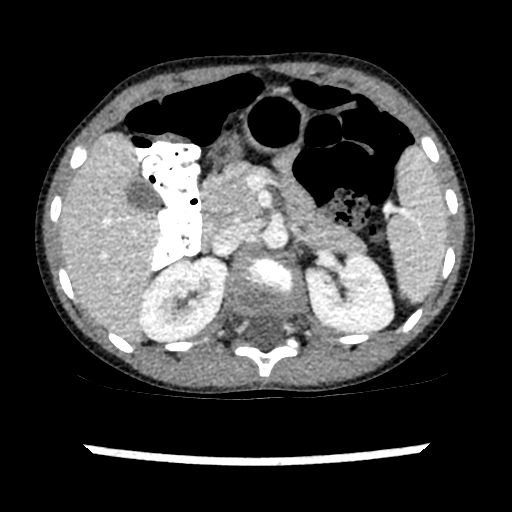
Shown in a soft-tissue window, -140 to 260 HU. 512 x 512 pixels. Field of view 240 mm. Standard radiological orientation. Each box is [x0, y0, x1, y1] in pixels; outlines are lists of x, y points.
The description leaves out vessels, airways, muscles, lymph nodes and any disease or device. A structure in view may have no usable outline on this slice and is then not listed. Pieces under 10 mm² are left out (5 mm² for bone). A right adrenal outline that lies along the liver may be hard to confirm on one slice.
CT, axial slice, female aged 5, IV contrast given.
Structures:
| Label | Position |
|---|---|
| Liver | outline 106,132 123,134 134,151 137,175 124,185 122,195 126,205 138,212 152,214 155,219 149,276 139,295 136,310 137,325 143,337 139,344 124,339 88,313 70,280 61,247 61,214 66,194 94,143 |
| Large intestine | outline 241,71 258,75 267,87 241,111 234,125 202,154 203,169 198,179 202,220 199,251 193,257 178,259 153,273 158,230 156,213 164,203 156,188 138,171 136,151 122,117 146,100; outline 293,78 355,88 403,120 416,135 418,142 407,145 400,152 395,165 393,191 380,205 385,236 382,242 370,243 355,231 323,216 309,193 293,177 291,164 302,146 308,120 304,108 286,88 286,82 |
| Gallbladder | [124, 177, 161, 212] |
| Right kidney | outline 207,255 223,261 227,266 216,317 191,337 168,343 154,341 145,334 139,320 144,290 168,266 186,259 193,262 |
| Duodenum | outline 204,210 228,218 239,220 237,223 229,224 217,231 213,237 211,244 212,249 209,253 204,253 201,249 204,229 |
| Pancreas | outline 240,161 263,166 269,169 276,177 277,183 273,187 253,174 248,174 245,177 246,185 257,198 260,206 259,211 246,217 238,218 206,208 202,203 204,183 209,178 217,176 227,166; [310, 228, 368, 254] |
| Stomach | outline 269,92 288,95 303,110 305,120 298,142 275,153 249,150 240,159 222,167 215,167 208,156 212,147 219,139 237,132 241,128 242,117 247,107 |
| Spinal canal | [244, 314, 285, 350] |
| Small intestine | outline 295,146 298,146 297,150 289,163 291,177 310,196 317,212 336,225 336,227 329,227 307,235 292,221 282,197 278,177 272,165 271,158 |
| Left kidney | outline 350,255 371,259 387,281 393,298 394,316 381,330 367,333 338,331 322,324 312,310 305,279 306,270 314,266 326,269 344,299 347,293 340,278 340,268 |
| Spleen | outline 412,145 422,149 433,169 446,214 445,252 439,273 428,296 415,304 406,302 398,292 387,235 389,220 401,208 396,188 398,163 405,149 |
| Bones | [50, 197, 61, 220]; [60, 271, 73, 296]; [70, 148, 85, 167]; [109, 334, 131, 351]; [167, 342, 190, 351]; outline 291,340 296,343 296,352 293,355 278,360 273,365 267,375 262,375 260,373 257,364 251,358 244,355 239,355 236,351 239,347 246,346 267,353 275,348 285,345; [250, 259, 291, 290]; [341, 334, 366, 343]; [403, 311, 420, 330]; [422, 138, 438, 161]; [442, 249, 454, 275]; [446, 190, 457, 212] |
| Skin surface | outline 288,52 334,53 370,62 394,77 440,128 463,172 473,213 473,254 459,297 442,325 416,352 387,372 349,387 314,392 205,394 171,391 139,381 105,363 82,345 65,325 46,291 36,257 35,220 38,198 50,163 68,135 90,111 119,83 145,68 189,57 |